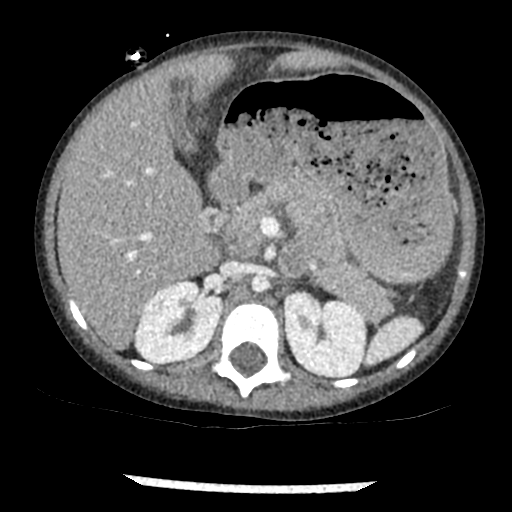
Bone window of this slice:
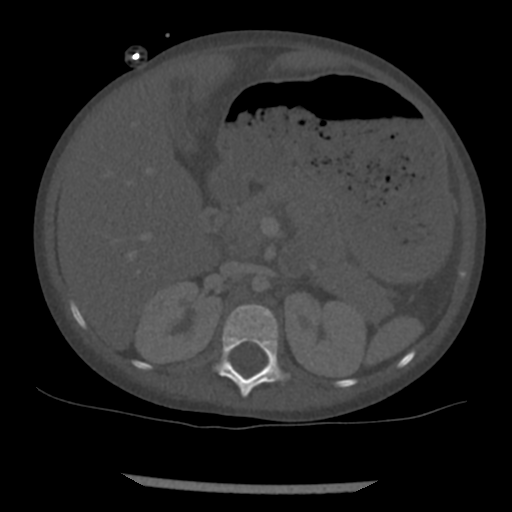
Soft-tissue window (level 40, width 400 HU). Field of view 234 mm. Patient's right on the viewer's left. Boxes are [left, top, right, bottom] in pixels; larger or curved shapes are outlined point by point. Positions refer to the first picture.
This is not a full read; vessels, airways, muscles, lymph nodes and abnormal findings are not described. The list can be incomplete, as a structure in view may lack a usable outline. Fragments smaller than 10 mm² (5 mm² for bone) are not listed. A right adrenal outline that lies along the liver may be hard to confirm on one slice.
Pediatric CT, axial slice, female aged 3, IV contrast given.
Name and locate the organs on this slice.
[{"structure": "liver", "location": ["outline 218,52 228,54 234,68 207,99 196,101 190,79 183,73 174,72 164,82 163,111 171,153 190,172 201,194 196,221 218,249 219,260 208,271 170,281 154,291 137,312 128,346 123,350 114,349 95,332 80,311 60,266 58,206 68,164 89,122 119,93 167,66", "outline 296,51 322,53 337,58 340,61 340,64 338,66 313,69 288,69 277,66 274,63 275,59 279,55"]},
{"structure": "gallbladder", "location": ["outline 173,74 181,75 188,82 185,122 197,146 197,151 194,155 188,155 180,149 168,125 165,107 165,87 167,79"]},
{"structure": "spleen", "location": ["outline 403,315 415,316 418,318 423,324 423,332 397,353 373,365 364,365 364,356 373,336 389,321"]},
{"structure": "stomach", "location": ["outline 338,71 367,74 399,88 422,108 441,137 447,159 452,237 443,263 425,279 414,283 391,283 367,271 349,245 334,201 295,160 271,179 249,179 245,195 240,200 222,201 208,190 208,177 221,159 216,148 220,119 228,101 240,87 263,78"]},
{"structure": "pancreas", "location": ["outline 256,192 261,192 265,195 273,207 274,212 262,217 258,222 262,241 257,255 252,258 242,258 232,254 226,249 220,239 219,233 235,211", "outline 340,261 353,262 390,293 394,302 394,310 390,316 383,318 376,324 370,323 355,305 324,289 316,281 314,274 319,269"]},
{"structure": "duodenum", "location": ["outline 207,206 217,207 221,209 226,215 225,221 221,227 216,231 206,230 198,220 200,212", "outline 293,240 297,241 301,245 305,257 305,265 302,273 299,276 286,277 280,272 278,268 278,256 283,247"]},
{"structure": "small intestine", "location": ["outline 294,163 329,197 347,246 346,257 326,263 317,260 294,232 282,204 274,203 265,192 264,185 277,178"]},
{"structure": "large intestine", "location": ["[189, 109, 210, 134]"]},
{"structure": "right kidney", "location": ["outline 182,281 195,282 205,298 221,298 223,307 216,328 206,347 198,354 171,363 151,363 139,353 134,342 139,315 155,293 169,284"]},
{"structure": "left kidney", "location": ["outline 297,290 311,293 321,306 332,299 347,302 363,317 366,326 365,346 359,366 351,375 318,375 304,368 295,358 285,333 284,298"]},
{"structure": "bones", "location": ["[70, 301, 86, 328]", "[132, 360, 152, 369]", "outline 245,304 263,306 273,314 277,323 277,363 281,371 289,376 283,380 262,382 254,386 244,397 239,387 230,378 221,376 214,367 221,361 222,334 226,320 233,310 with a hole 247,340 256,343 265,352 268,362 260,371 245,378 234,369 227,356 234,347", "[335, 379, 357, 387]", "[397, 350, 415, 367]"]},
{"structure": "skin surface", "location": ["outline 248,30 328,38 368,52 398,70 431,100 453,127 471,161 483,201 485,235 481,272 469,311 452,342 430,367 394,393 361,409 318,421 275,421 180,410 153,403 119,387 92,368 66,339 48,306 36,264 34,223 40,184 56,145 79,112 125,70 151,60 163,50 211,34"]}]